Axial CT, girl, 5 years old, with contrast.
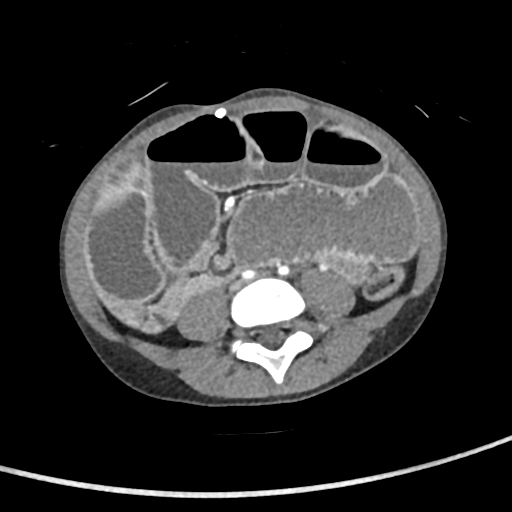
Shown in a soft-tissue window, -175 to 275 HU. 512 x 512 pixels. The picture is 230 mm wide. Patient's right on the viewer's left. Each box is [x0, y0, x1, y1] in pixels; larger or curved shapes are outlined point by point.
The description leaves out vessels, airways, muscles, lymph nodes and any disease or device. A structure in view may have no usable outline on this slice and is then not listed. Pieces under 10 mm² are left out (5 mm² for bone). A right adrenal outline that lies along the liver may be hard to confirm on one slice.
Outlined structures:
The small bowel is at outline 262,109 297,109 311,120 327,118 378,145 387,157 388,168 404,179 417,205 419,240 413,255 403,261 374,266 356,286 339,273 311,260 240,267 228,251 230,218 227,217 219,225 217,248 202,271 178,275 156,295 137,304 98,290 88,269 85,228 112,162 196,114 211,112 233,116. Large bowel at outline 235,268 238,269 238,272 232,279 221,285 197,292 169,326 154,333 138,330 123,322 103,303 98,295 100,293 131,306 145,306 160,299 170,285 179,278 194,278 206,274 225,274; [212, 255, 231, 270]; outline 392,265 400,265 406,271 401,285 393,293 382,299 371,300 366,298 363,292 363,286 366,280 376,271. The bone is at outline 263,278 273,278 286,284 303,300 304,308 297,315 287,320 241,326 232,317 233,299 246,286; outline 298,331 308,334 312,338 312,342 308,347 299,351 292,358 280,383 277,383 263,366 256,362 239,358 232,350 233,344 239,340 242,343 258,343 266,349 275,351 278,350 291,335. Body surface (skin): outline 258,89 294,92 361,116 389,134 413,157 433,185 445,217 447,247 439,289 418,329 398,350 370,369 317,395 288,403 245,406 205,406 152,397 130,387 106,367 70,311 59,272 59,240 64,216 76,190 93,166 148,115 171,106 210,107.